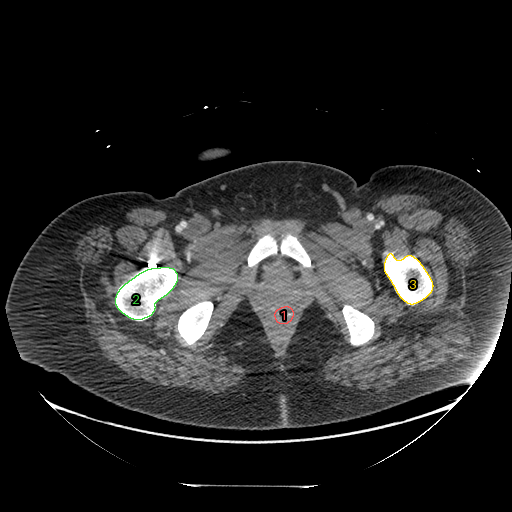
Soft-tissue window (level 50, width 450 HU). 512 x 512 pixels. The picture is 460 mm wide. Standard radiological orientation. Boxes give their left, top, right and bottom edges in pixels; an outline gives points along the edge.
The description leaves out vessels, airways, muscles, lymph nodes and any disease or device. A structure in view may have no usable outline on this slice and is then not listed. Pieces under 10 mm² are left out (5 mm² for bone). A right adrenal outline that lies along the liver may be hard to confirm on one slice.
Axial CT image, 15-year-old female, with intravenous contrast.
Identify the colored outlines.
1: rectum
2: right proximal femur
3: left proximal femur
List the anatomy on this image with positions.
Right proximal femur: left=115, top=267, right=177, bottom=319
Rectum: left=274, top=306, right=293, bottom=323
Left proximal femur: left=384, top=253, right=433, bottom=304
Other bones: left=178, top=301, right=213, bottom=344; outline (266, 235) (269, 235) (275, 241) (277, 247) (276, 252) (266, 256) (254, 265) (250, 266) (248, 264) (249, 254) (258, 241); outline (288, 235) (296, 238) (310, 258) (309, 267) (303, 265) (298, 260) (285, 253) (284, 254) (281, 251) (282, 242); left=342, top=305, right=374, bottom=345
Skin surface: outline (276, 160) (323, 164) (341, 170) (359, 182) (387, 166) (426, 166) (464, 180) (496, 206) (511, 230) (510, 293) (492, 355) (470, 386) (428, 395) (364, 419) (332, 427) (278, 433) (230, 433) (174, 425) (122, 409) (22, 357) (7, 315) (9, 289) (31, 245) (60, 213) (87, 198) (113, 192) (145, 192) (165, 198) (222, 172)